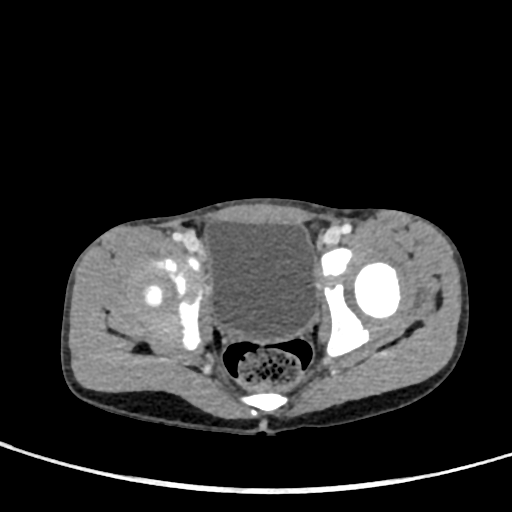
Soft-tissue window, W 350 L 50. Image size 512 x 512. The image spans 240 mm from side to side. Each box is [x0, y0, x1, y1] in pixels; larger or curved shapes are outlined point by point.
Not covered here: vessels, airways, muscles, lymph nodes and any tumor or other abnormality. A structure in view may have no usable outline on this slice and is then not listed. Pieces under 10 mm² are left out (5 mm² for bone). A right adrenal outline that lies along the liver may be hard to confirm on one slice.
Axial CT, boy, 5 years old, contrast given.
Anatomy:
| Structure | Location |
|---|---|
| Large bowel | [308, 219, 320, 232] |
| Bladder | outline 216,217 293,221 305,228 315,253 320,288 317,317 305,332 282,339 260,340 231,333 212,320 204,229 |
| Rectum | outline 297,337 307,338 312,343 314,359 308,371 285,393 244,391 226,374 220,362 221,347 233,339 277,342 |
| Head of the right femur | [142, 284, 162, 307] |
| Head of the left femur | [355, 262, 400, 317] |
| Remaining bones | [159, 259, 176, 271]; [172, 274, 185, 294]; [179, 297, 200, 349]; [243, 393, 286, 410]; [322, 248, 351, 275]; outline 338,284 343,288 343,300 346,306 359,320 362,328 367,330 368,339 361,345 349,351 332,356 328,353 328,343 332,331 332,319 330,307 325,295 325,289 328,288 331,290 |
| Body surface (skin) | outline 242,198 288,198 340,208 400,210 420,216 443,230 461,256 469,298 465,342 447,377 423,397 391,412 342,425 273,435 243,435 162,425 111,413 79,399 64,377 60,337 68,279 82,252 100,235 125,222 178,214 |